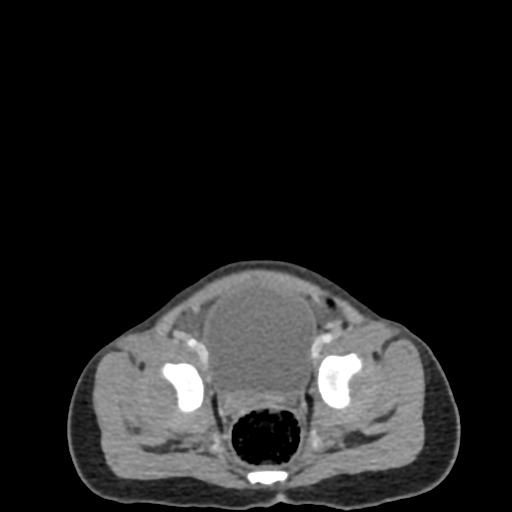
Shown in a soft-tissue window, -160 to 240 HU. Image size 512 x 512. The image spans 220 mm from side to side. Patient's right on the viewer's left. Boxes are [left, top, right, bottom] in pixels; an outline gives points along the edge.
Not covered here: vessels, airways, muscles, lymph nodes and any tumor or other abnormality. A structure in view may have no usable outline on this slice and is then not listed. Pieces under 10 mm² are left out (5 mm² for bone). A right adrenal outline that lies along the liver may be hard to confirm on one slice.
Pediatric CT, axial slice, girl under 2 years old, with contrast.
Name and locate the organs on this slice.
| Structure | Location |
|---|---|
| Small intestine | [176, 306, 209, 337] |
| Urinary bladder | outline 250,279 263,280 296,294 314,314 316,334 310,350 308,377 304,390 299,394 223,391 213,382 204,337 206,319 221,296 |
| Uterus and cervix | outline 227,392 248,395 287,396 288,400 286,403 252,403 245,405 232,413 226,415 224,413 223,405 225,395 |
| Rectum | outline 257,404 288,406 301,415 304,425 301,449 284,467 275,469 243,467 235,461 230,452 227,436 231,419 238,411 |
| Large intestine | [316, 295, 342, 323] |
| Bones | [163, 363, 203, 411]; [248, 471, 286, 483]; [318, 354, 361, 408] |
| Skin surface | outline 242,260 281,260 313,270 379,314 404,326 425,343 449,383 459,414 457,454 447,474 434,487 412,497 355,511 282,502 270,507 234,511 114,501 94,492 82,480 70,455 66,424 74,388 86,365 109,342 183,288 223,265 |